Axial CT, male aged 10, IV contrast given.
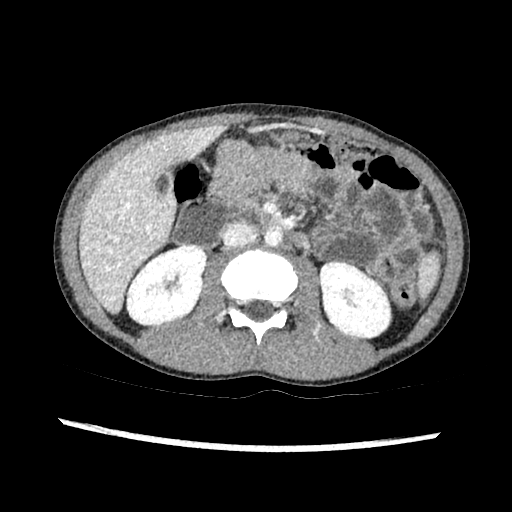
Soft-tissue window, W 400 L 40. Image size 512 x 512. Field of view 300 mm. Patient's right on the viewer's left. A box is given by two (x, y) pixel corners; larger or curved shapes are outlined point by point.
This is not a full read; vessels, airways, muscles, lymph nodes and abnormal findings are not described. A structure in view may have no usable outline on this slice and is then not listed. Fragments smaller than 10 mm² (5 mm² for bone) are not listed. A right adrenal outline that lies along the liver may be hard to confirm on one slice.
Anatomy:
- Liver: outline (209, 126) (225, 128) (193, 157) (160, 168) (153, 174) (152, 191) (160, 197) (171, 195) (175, 199) (173, 222) (164, 242) (129, 279) (120, 310) (116, 313) (109, 311) (90, 289) (80, 257) (82, 217) (94, 188) (113, 165) (146, 142) (174, 132); about 39.7 cm² on this slice
- Right kidney: outline (181, 246) (200, 248) (206, 255) (201, 272) (201, 288) (193, 307) (187, 314) (172, 321) (153, 325) (137, 322) (127, 309) (127, 294) (133, 280) (152, 259); about 15.9 cm² on this slice
- Gallbladder: (153, 169)-(171, 196); about 1.5 cm² on this slice
- Duodenum: outline (200, 198) (215, 198) (235, 204) (256, 205) (271, 216) (276, 224) (260, 231) (245, 222) (230, 223) (225, 228) (219, 242) (212, 248) (176, 243) (172, 238) (172, 231) (182, 208) (188, 202); (286, 230)-(307, 246); about 11.8 cm² on this slice
- Large intestine: (173, 162)-(203, 207); (329, 135)-(384, 158); (390, 271)-(416, 311); about 9.3 cm² on this slice
- Small intestine: outline (224, 140) (274, 147) (322, 143) (343, 159) (369, 160) (382, 155) (393, 156) (418, 177) (421, 204) (433, 220) (433, 229) (422, 243) (423, 253) (417, 268) (404, 269) (391, 279) (382, 280) (367, 267) (320, 259) (312, 247) (311, 233) (317, 224) (336, 216) (314, 195) (293, 194) (276, 184) (264, 184) (238, 197) (213, 195) (208, 183) (215, 172) (218, 145); about 57.9 cm² on this slice
- Pancreas: (232, 198)-(256, 203)
- Left kidney: outline (329, 262) (354, 266) (380, 286) (390, 306) (389, 324) (382, 332) (368, 338) (356, 337) (341, 331) (330, 322) (324, 309) (320, 284) (320, 270); about 14.0 cm² on this slice
- Spleen: (417, 248)-(439, 300); about 2.8 cm² on this slice
- Skeleton: outline (257, 249) (281, 256) (289, 262) (297, 276) (296, 287) (284, 300) (276, 303) (278, 304) (274, 304) (268, 299) (250, 298) (244, 301) (234, 298) (222, 284) (221, 277) (227, 265) (240, 254); outline (232, 308) (244, 314) (255, 322) (263, 322) (282, 310) (284, 310) (286, 313) (286, 319) (285, 323) (281, 327) (272, 326) (268, 328) (263, 333) (260, 342) (258, 343) (256, 341) (255, 334) (249, 326) (235, 326) (232, 323) (232, 319) (229, 313) (230, 309)
- Outer skin contour: outline (244, 102) (303, 106) (347, 114) (411, 145) (449, 182) (467, 222) (467, 278) (452, 315) (421, 349) (373, 375) (327, 387) (296, 386) (256, 376) (222, 380) (183, 379) (157, 371) (114, 349) (87, 329) (72, 311) (56, 274) (54, 231) (64, 194) (81, 167) (116, 138) (146, 124) (197, 108)